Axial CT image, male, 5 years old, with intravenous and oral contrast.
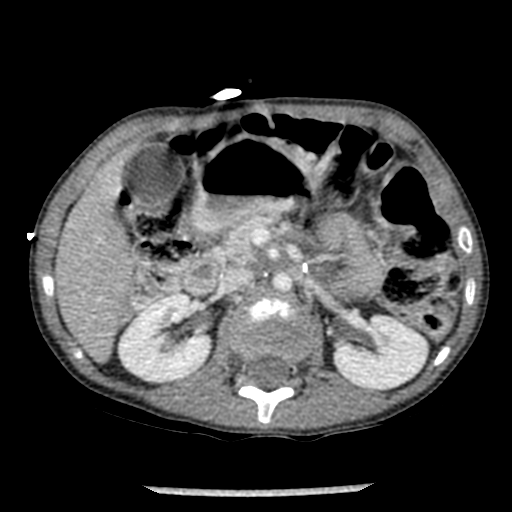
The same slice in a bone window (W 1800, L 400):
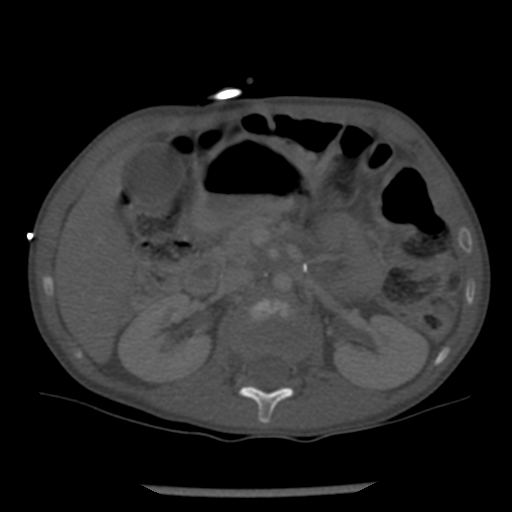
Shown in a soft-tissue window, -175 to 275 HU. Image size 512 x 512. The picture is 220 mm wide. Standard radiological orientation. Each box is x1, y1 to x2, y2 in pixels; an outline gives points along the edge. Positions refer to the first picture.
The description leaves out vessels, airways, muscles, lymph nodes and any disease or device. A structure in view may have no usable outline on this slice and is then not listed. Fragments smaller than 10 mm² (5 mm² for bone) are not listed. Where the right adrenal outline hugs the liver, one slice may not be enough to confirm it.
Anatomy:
Liver at outline [139, 140, 142, 141, 121, 163, 119, 189, 111, 205, 129, 249, 132, 280, 117, 316, 117, 331, 107, 356, 97, 361, 73, 332, 60, 303, 57, 287, 59, 246, 68, 218, 99, 168]. Large intestine: outline [261, 111, 317, 116, 367, 128, 391, 141, 415, 165, 450, 224, 457, 245, 460, 302, 455, 321, 445, 337, 437, 340, 424, 335, 376, 299, 374, 293, 382, 280, 382, 265, 372, 240, 354, 215, 343, 210, 326, 211, 310, 227, 299, 225, 288, 217, 310, 216, 318, 209, 321, 199, 318, 164, 311, 154, 299, 147, 255, 133, 226, 139, 197, 164, 186, 197, 182, 231, 207, 250, 185, 261, 180, 273, 179, 291, 152, 299, 120, 326, 120, 316, 130, 298, 135, 277, 132, 249, 114, 209, 121, 187, 127, 187, 141, 206, 154, 208, 170, 201, 184, 184, 181, 156, 166, 142, 148, 138, 160, 132, 218, 124]. Right kidney at outline [176, 294, 188, 298, 191, 312, 168, 327, 166, 343, 174, 345, 191, 334, 208, 333, 209, 349, 203, 362, 192, 372, 175, 379, 151, 382, 127, 368, 119, 355, 118, 344, 128, 326, 146, 308]. Gallbladder: outline [148, 144, 166, 146, 178, 158, 182, 173, 181, 184, 175, 193, 156, 205, 146, 205, 140, 202, 122, 180, 122, 170, 126, 159]. Duodenum at x1=182 y1=255 x2=219 y2=295. The stomach is at outline [248, 136, 284, 144, 313, 160, 319, 182, 316, 206, 313, 211, 303, 214, 280, 213, 266, 207, 251, 209, 233, 217, 214, 242, 204, 245, 184, 229, 196, 173, 221, 145]. The pancreas is at outline [261, 210, 267, 210, 280, 215, 289, 223, 289, 231, 286, 235, 280, 235, 266, 227, 256, 227, 252, 229, 249, 232, 249, 240, 254, 257, 252, 264, 246, 266, 224, 264, 210, 253, 224, 241, 233, 222]. Spinal canal: x1=250 y1=358 x2=287 y2=388. Small intestine at outline [330, 212, 348, 214, 354, 220, 365, 234, 379, 264, 380, 276, 375, 287, 360, 301, 350, 301, 329, 287, 330, 275, 344, 259, 341, 252, 319, 246, 318, 227, 322, 218]. Left kidney at outline [376, 315, 386, 316, 401, 323, 427, 342, 427, 354, 421, 368, 406, 381, 383, 389, 365, 388, 355, 384, 339, 370, 334, 360, 335, 351, 341, 343, 351, 343, 365, 351, 377, 350, 383, 345, 370, 325, 370, 320]. Bones at x1=43 y1=276 x2=53 y2=295; outline [246, 385, 252, 385, 266, 393, 272, 392, 281, 387, 290, 387, 293, 390, 293, 394, 279, 401, 274, 407, 269, 417, 269, 421, 264, 423, 258, 419, 258, 405, 256, 402, 251, 398, 239, 394, 239, 390]; x1=249 y1=298 x2=292 y2=320; x1=434 y1=347 x2=449 y2=364; x1=457 y1=227 x2=471 y2=252; x1=465 y1=281 x2=474 y2=303. The skin surface is at outline [246, 97, 256, 100, 355, 99, 393, 108, 414, 122, 429, 138, 456, 176, 473, 208, 485, 243, 489, 272, 487, 304, 479, 330, 461, 360, 430, 394, 382, 423, 332, 435, 284, 438, 232, 434, 163, 419, 106, 398, 84, 386, 58, 360, 38, 327, 29, 289, 32, 231, 46, 197, 76, 157, 109, 126, 132, 113, 160, 106, 198, 106].